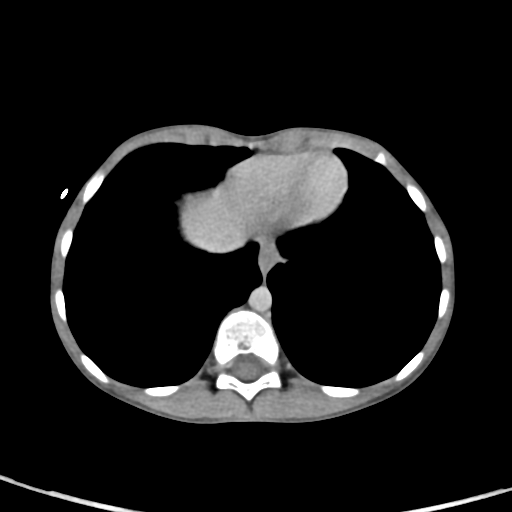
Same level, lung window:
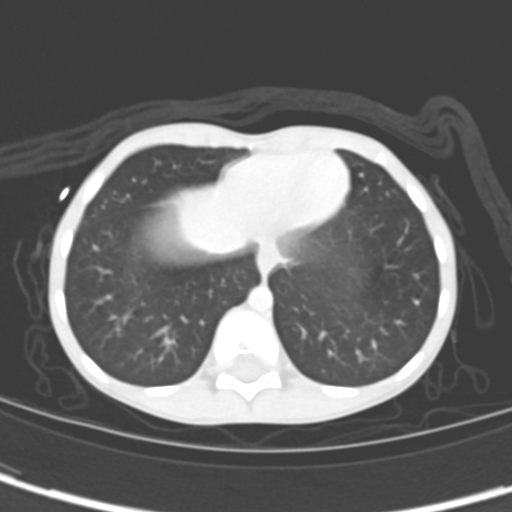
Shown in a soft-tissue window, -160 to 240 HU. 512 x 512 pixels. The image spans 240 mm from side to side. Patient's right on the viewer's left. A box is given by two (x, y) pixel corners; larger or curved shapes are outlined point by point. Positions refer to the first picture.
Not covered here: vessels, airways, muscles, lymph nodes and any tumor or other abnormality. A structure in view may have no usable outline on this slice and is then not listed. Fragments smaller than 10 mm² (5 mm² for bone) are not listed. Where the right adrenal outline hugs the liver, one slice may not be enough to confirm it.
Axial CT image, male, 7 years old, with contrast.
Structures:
[{"structure": "right lung", "location": ["outline (156, 144) (229, 146) (248, 150) (245, 157) (225, 165) (213, 184) (184, 189) (168, 200) (169, 208) (159, 232) (166, 243) (207, 256) (233, 254) (255, 245) (255, 263) (261, 280) (242, 303) (228, 309) (219, 320) (203, 362) (188, 379) (173, 385) (143, 387) (115, 379) (82, 350) (66, 314) (64, 276) (74, 233) (86, 205) (127, 156)"], "area": "about 66.9 cm² on this slice"},
{"structure": "liver", "location": ["outline (222, 183) (226, 183) (245, 203) (269, 219) (273, 228) (250, 235) (234, 249) (215, 252) (188, 239) (182, 226) (182, 213) (186, 202) (192, 196) (209, 192)"], "area": "about 8.9 cm² on this slice"},
{"structure": "heart", "location": ["outline (304, 150) (325, 150) (334, 155) (346, 171) (345, 189) (337, 205) (322, 218) (305, 225) (292, 227) (271, 219) (242, 198) (227, 180) (226, 175) (233, 166) (254, 155)"], "area": "about 15.1 cm² on this slice"},
{"structure": "spinal canal", "location": ["outline (245, 354) (258, 357) (263, 364) (263, 371) (261, 375) (255, 379) (240, 379) (234, 374) (232, 370) (232, 364) (234, 360) (238, 356)"]},
{"structure": "esophagus", "location": ["(260, 249)-(276, 270)"]},
{"structure": "left lung", "location": ["outline (339, 148) (382, 166) (407, 193) (423, 215) (433, 240) (441, 285) (437, 314) (421, 348) (392, 375) (358, 387) (319, 383) (294, 366) (272, 320) (274, 298) (268, 286) (268, 275) (278, 265) (285, 266) (292, 260) (286, 253) (289, 245) (298, 237) (317, 231) (342, 207) (350, 189) (350, 174) (336, 152)"], "area": "about 59.4 cm² on this slice"},
{"structure": "skeleton", "location": ["(56, 291)-(64, 319)", "(61, 231)-(71, 255)", "(81, 356)-(107, 381)", "(83, 175)-(103, 201)", "(146, 386)-(177, 396)", "outline (239, 311) (253, 312) (268, 324) (277, 345) (277, 355) (272, 364) (252, 351) (239, 352) (223, 364) (216, 358) (215, 348) (221, 325) (231, 314)", "outline (271, 372) (275, 372) (277, 374) (280, 384) (279, 386) (263, 387) (258, 390) (250, 399) (247, 399) (236, 389) (220, 388) (216, 384) (221, 374) (231, 376) (242, 383) (250, 384) (258, 380) (263, 375)", "(322, 386)-(357, 397)", "(376, 154)-(383, 162)", "(396, 353)-(422, 379)", "(408, 185)-(425, 209)", "(435, 237)-(445, 261)", "(439, 290)-(448, 316)"]},
{"structure": "outer skin contour", "location": ["outline (174, 126) (207, 126) (239, 136) (298, 127) (326, 128) (369, 140) (396, 162) (435, 212) (445, 230) (451, 252) (451, 304) (447, 322) (431, 357) (411, 381) (375, 403) (327, 419) (290, 423) (193, 423) (144, 410) (107, 391) (83, 371) (62, 336) (54, 311) (54, 258) (59, 232) (79, 194) (122, 147) (138, 136)"]}]